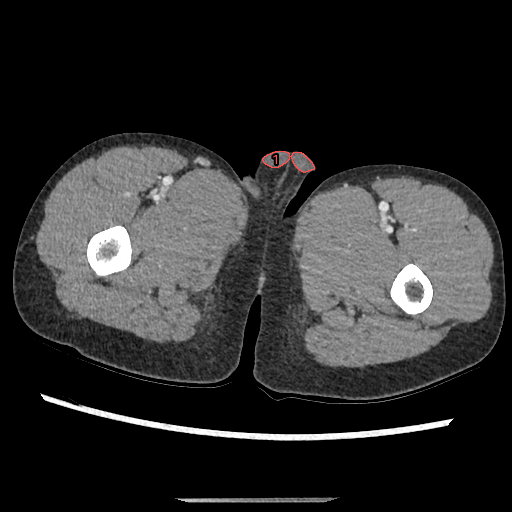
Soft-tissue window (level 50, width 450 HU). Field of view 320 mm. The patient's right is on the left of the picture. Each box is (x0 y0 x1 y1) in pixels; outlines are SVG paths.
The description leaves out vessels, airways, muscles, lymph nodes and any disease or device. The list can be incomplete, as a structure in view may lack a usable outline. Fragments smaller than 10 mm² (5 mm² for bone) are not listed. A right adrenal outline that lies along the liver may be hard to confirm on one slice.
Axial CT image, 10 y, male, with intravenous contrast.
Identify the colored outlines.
1: gonad (testis)
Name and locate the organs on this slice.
Gonad (testis): outline M275 151H285L288 152L290 156L293 152H301L312 162L314 169L305 172L299 170L294 165L290 156L285 163L278 167H271L265 164L262 158L267 154Z; about 2.7 cm² on this slice
Skeleton: outline M114 226H121L126 230L131 246V259L124 269L106 275H99L95 272L88 261L87 247L95 234Z; outline M408 264H413L418 267L430 282L432 288L430 303L419 313L406 312L393 300L390 294V290L395 278Z
Outer skin contour: outline M128 132L165 134L189 140L212 151L243 174L251 172L272 152L295 151L309 156L316 169L304 177L286 205L284 216L295 214L327 178L360 166H415L456 179L484 204L501 242L505 304L493 346L476 364L426 387L381 399L352 400L278 393L257 379L253 368L255 346L261 330L259 295L248 309L239 363L225 378L214 383H178L136 375L99 363L41 337L22 319L12 286L16 248L26 217L43 187L68 159L97 140Z